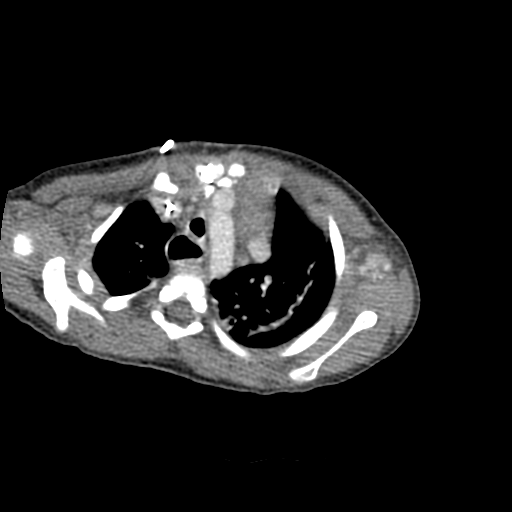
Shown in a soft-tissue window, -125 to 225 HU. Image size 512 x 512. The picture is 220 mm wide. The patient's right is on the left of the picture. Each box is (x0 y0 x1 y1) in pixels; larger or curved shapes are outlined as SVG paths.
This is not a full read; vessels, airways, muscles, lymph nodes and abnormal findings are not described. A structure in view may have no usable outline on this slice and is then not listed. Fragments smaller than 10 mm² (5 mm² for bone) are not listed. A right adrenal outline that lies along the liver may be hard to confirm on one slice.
CT, axial slice, male under 2 years old, IV and oral contrast given.
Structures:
- Right lung: outline M138 201L147 202L163 223L173 227L174 236L186 237L199 248L200 253L196 257L169 259L164 275L151 277L146 285L130 293L113 295L94 269V252L125 209Z
- Vertebral canal: (166 299 192 326)
- Esophagus: (167 234 203 260)
- Left lung: outline M282 191L329 244L333 256V287L325 307L309 326L276 345L255 347L234 337V325L229 317L221 314L211 285L237 268L262 264L271 257L277 199Z with a hole M266 274L271 276L272 282L263 295L259 285Z
- Bone: (14 234 31 255); outline M58 256L64 260V276L67 287L78 299L92 307L102 318L100 320L90 313L70 305L67 311L66 327L64 329H60L58 327L56 323V312L44 295V281L42 277L46 263Z; (78 270 93 293); outline M118 207H121L122 209L118 216L106 229L100 238L93 242L91 240L92 234Z; (103 295 133 310); outline M156 310L161 313L166 322L175 324L183 329L195 321L199 322L202 328L194 333L183 335L177 338H171L165 330L153 319L152 313Z; (154 172 177 193); outline M178 275H191L198 278L201 281L203 285V297L205 299L206 304L205 310L203 312H198L192 307L190 301L186 297L185 292L168 302H163L160 300L159 295L162 289L165 286L169 285L171 280Z; outline M214 325H216L230 340L243 350L245 352V355H239L225 346L218 336Z; outline M332 311L335 312L333 321L328 328L312 344L297 353L290 355L282 354L297 339L313 327L325 315Z; outline M367 310L372 311L376 315L377 317L375 323L370 327L361 329L353 333L337 349L328 355L319 365L314 377L311 379H295L290 375L294 370L307 366L328 352L347 333L353 325L356 318L363 311Z; (329 218 344 275)
- Body surface (skin): outline M191 141L276 148L316 162L350 184L396 234L413 267L419 308L415 322L402 343L386 357L342 381L304 391L260 394L201 383L169 371L94 355L47 337L8 310L0 272V231L11 191L63 166L154 147L166 152L178 143Z